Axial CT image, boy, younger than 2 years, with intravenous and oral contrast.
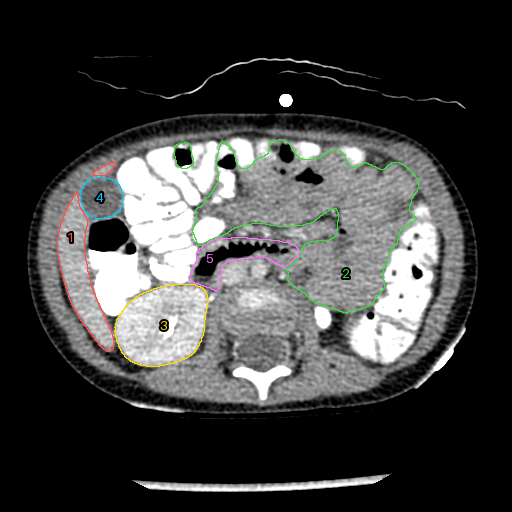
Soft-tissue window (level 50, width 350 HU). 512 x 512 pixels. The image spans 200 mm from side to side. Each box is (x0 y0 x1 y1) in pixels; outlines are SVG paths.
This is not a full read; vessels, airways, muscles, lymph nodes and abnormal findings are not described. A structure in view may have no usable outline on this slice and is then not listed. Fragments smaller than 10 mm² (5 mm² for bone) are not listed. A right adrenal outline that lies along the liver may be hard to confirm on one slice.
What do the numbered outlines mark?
1: liver
2: small intestine
3: right kidney
4: gallbladder
5: duodenum
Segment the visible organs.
Liver: outline M76 192L79 205L87 218L84 250L91 286L113 336L114 344L110 351H106L98 344L74 310L66 291L58 259L57 237L60 222Z; (92 161 115 176). Gallbladder: (80 177 122 218). Large intestine at outline M211 139L218 142L214 158L217 179L201 204L193 209L195 217L191 234L197 247L187 280L150 287L129 299L116 315H108L94 290L85 244L92 220L111 218L123 207L124 191L116 177L118 166L144 150L170 144L175 165L186 170L195 163L192 143Z; outline M236 135L245 137L265 136L272 139L268 142L267 151L265 153L259 155L249 165L243 167L238 164L234 149L226 141L229 137Z; outline M290 140L312 141L355 146L362 149L365 152V156L363 160L357 165L350 164L345 153L340 149H328L316 157L304 158L296 153Z; outline M421 198L429 205L438 230L439 263L435 287L410 346L392 363L380 365L357 354L346 344L343 325L350 314L371 307L385 289L384 272L390 254L398 245L401 232L418 219L411 207Z. Right kidney: outline M171 284H195L205 290L208 302L201 341L191 355L173 363L159 366L134 363L124 356L118 346L114 331L116 319L139 294Z. The small intestine is at (174 142 194 168); outline M278 139L287 141L303 159L339 150L353 167L366 162L383 169L391 162H399L417 178L418 188L409 206L416 219L399 232L397 243L391 248L383 269L384 288L372 304L342 312L315 303L286 278V268L299 256L305 243L328 240L335 235L338 219L335 208L303 225L252 223L235 227L202 245L196 242L192 232L195 209L204 202V197L218 181L215 160L220 142L222 140L229 145L237 164L246 168L268 152L271 141Z. The duodenum is at outline M231 237L288 242L295 245L299 253L286 266H281L262 256L227 261L221 267L219 288L216 291L190 281L189 277L198 249L216 238Z. Bones at outline M279 365L285 366L290 370V372L287 375H281L275 378L269 384L267 387L266 397L264 399L260 398L259 391L252 381L244 377L235 376L233 374V371L241 366L263 373Z. Skin surface: outline M206 113H306L360 120L405 134L423 145L441 163L457 187L471 218L477 247V282L461 336L418 386L383 401L347 407L327 406L272 413H182L141 407L114 397L82 377L58 352L40 323L28 281V233L43 191L77 156L118 132L163 118Z.